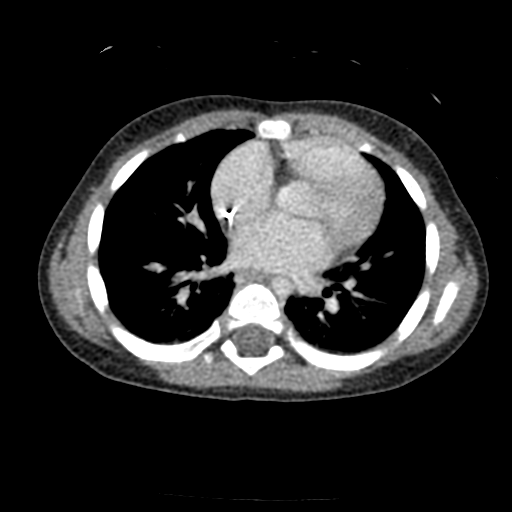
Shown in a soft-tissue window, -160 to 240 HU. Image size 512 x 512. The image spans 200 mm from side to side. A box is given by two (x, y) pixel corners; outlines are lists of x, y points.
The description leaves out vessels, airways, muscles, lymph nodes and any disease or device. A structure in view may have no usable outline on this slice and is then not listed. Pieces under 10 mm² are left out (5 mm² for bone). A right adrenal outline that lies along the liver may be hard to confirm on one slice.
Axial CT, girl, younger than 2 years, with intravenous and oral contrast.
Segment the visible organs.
Spinal canal: (236, 325)-(267, 352). Right lung at outline (215, 130) (244, 130) (251, 134) (219, 160) (209, 181) (211, 210) (225, 240) (223, 258) (218, 263) (210, 263) (201, 254) (199, 267) (191, 269) (174, 269) (158, 261) (150, 261) (144, 267) (166, 275) (167, 286) (175, 289) (171, 298) (184, 310) (188, 309) (192, 294) (198, 294) (205, 282) (227, 281) (230, 284) (229, 298) (220, 313) (201, 331) (162, 339) (141, 335) (130, 329) (112, 308) (102, 275) (99, 252) (106, 211) (119, 189) (148, 159) (171, 146) with a hole (195, 203) (208, 231) (206, 238) (193, 226) (184, 226) (177, 220) (183, 210) (189, 210). The left lung is at outline (377, 163) (392, 170) (419, 211) (425, 232) (423, 276) (409, 308) (384, 338) (356, 350) (332, 349) (307, 339) (287, 315) (285, 307) (290, 298) (314, 299) (319, 302) (316, 316) (323, 320) (340, 309) (342, 295) (354, 292) (357, 283) (354, 267) (361, 270) (367, 267) (366, 263) (358, 262) (359, 251) (378, 227) (386, 201) (385, 184). Heart at outline (311, 135) (332, 136) (354, 149) (371, 165) (384, 189) (380, 217) (362, 243) (327, 267) (309, 272) (285, 272) (262, 267) (240, 255) (226, 237) (212, 204) (214, 174) (222, 160) (243, 143). Esophagus: (238, 268)-(265, 279). Skeleton at (87, 266)-(107, 311); (88, 205)-(103, 252); outline (143, 151) (147, 153) (140, 163) (119, 186) (115, 189) (112, 189) (111, 185) (113, 179) (118, 171) (128, 161); outline (216, 321) (219, 326) (219, 335) (196, 356) (180, 362) (165, 362) (141, 358) (130, 351) (115, 336) (112, 330) (114, 327) (120, 328) (136, 338) (155, 345) (177, 345) (189, 342) (205, 333); outline (228, 340) (233, 344) (236, 349) (236, 354) (240, 358) (265, 357) (273, 346) (278, 346) (283, 353) (280, 357) (263, 365) (254, 373) (249, 374) (234, 363) (222, 350) (222, 345); (229, 284)-(282, 333); (259, 120)-(289, 138); outline (289, 332) (291, 333) (291, 337) (296, 342) (301, 342) (319, 352) (326, 354) (337, 356) (355, 356) (375, 351) (380, 351) (381, 354) (371, 363) (359, 369) (327, 369) (324, 367) (319, 367) (307, 360) (292, 345) (289, 339); (397, 167)-(425, 208); (399, 291)-(429, 340); (426, 223)-(439, 272); (434, 282)-(457, 323). Outer skin contour: outline (202, 95) (350, 102) (398, 120) (427, 143) (443, 165) (475, 224) (488, 273) (481, 315) (469, 336) (451, 356) (417, 379) (378, 393) (320, 401) (234, 401) (167, 393) (116, 381) (87, 366) (64, 346) (46, 317) (38, 289) (40, 255) (54, 220) (92, 160) (116, 132) (154, 108).